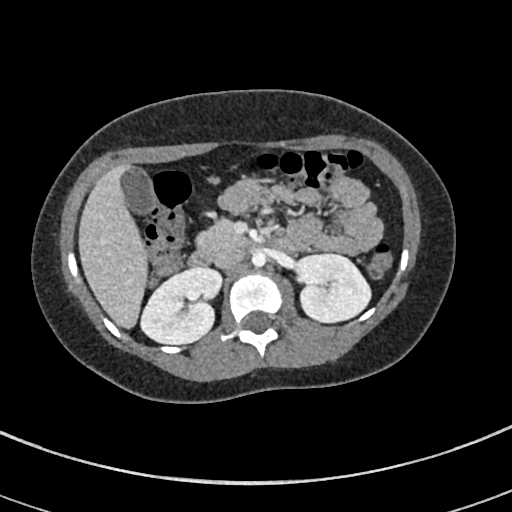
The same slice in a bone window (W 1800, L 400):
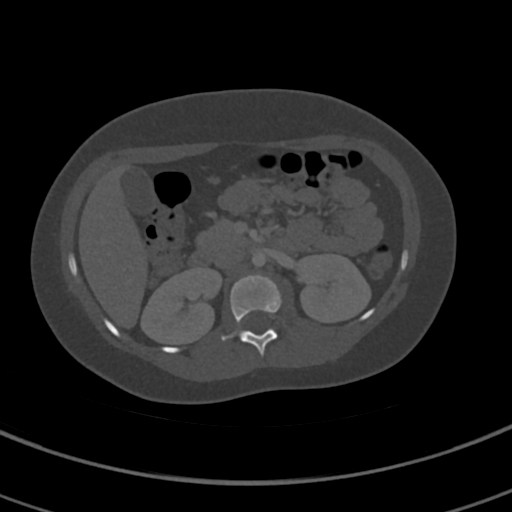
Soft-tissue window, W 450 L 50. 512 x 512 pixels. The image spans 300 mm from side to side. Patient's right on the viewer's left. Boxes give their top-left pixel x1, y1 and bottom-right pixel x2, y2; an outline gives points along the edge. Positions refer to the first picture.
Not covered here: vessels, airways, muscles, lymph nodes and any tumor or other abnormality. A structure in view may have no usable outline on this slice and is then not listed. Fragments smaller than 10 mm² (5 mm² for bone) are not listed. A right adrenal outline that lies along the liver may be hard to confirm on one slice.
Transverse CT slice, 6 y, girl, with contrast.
Outlined structures:
- Spinal canal: x1=244 y1=310 x2=270 y2=333
- Liver: outline [125, 163, 127, 165, 117, 173, 116, 186, 146, 260, 145, 286, 132, 328, 116, 323, 94, 295, 84, 275, 78, 244, 82, 213, 94, 186, 106, 172]
- Gallbladder: x1=118 y1=165 x2=153 y2=215
- Pancreas: outline [224, 217, 232, 222, 233, 230, 237, 234, 246, 236, 249, 239, 250, 244, 244, 247, 238, 247, 221, 242, 206, 247, 196, 247, 194, 242, 196, 235, 199, 232, 209, 228, 219, 219]
- Duodenum: outline [277, 235, 288, 235, 293, 237, 297, 243, 297, 251, 294, 254, 288, 254, 271, 247, 260, 246, 252, 248, 248, 254, 234, 252, 220, 253, 207, 266, 190, 266, 187, 262, 190, 255, 196, 249, 209, 248, 219, 244, 224, 244, 235, 248, 246, 248, 254, 243, 264, 244]
- Small intestine: outline [343, 176, 356, 178, 369, 188, 371, 192, 366, 200, 375, 204, 376, 215, 383, 223, 380, 240, 369, 250, 354, 256, 336, 251, 300, 253, 297, 239, 286, 232, 289, 220, 310, 211, 326, 226, 341, 205, 334, 199, 323, 200, 314, 207, 275, 200, 269, 205, 253, 206, 242, 215, 235, 215, 217, 203, 221, 192, 242, 178, 252, 178, 266, 186, 283, 184, 293, 190, 311, 188, 325, 196]
- Large intestine: outline [170, 168, 181, 169, 188, 173, 194, 188, 193, 194, 183, 208, 185, 237, 181, 256, 184, 266, 149, 290, 147, 284, 151, 262, 142, 237, 141, 220, 155, 207, 151, 175, 158, 170]; outline [349, 148, 361, 151, 365, 160, 360, 166, 337, 178, 328, 191, 308, 186, 292, 187, 284, 181, 276, 170, 262, 172, 252, 162, 253, 157, 262, 152, 322, 150, 344, 153]; x1=366 y1=242 x2=393 y2=280
- Right kidney: outline [191, 268, 210, 268, 221, 275, 221, 288, 207, 301, 215, 312, 213, 325, 204, 336, 188, 344, 169, 345, 154, 341, 140, 327, 140, 319, 150, 296, 170, 277]
- Left kidney: outline [321, 253, 334, 253, 348, 258, 371, 290, 371, 297, 366, 306, 349, 319, 321, 322, 308, 316, 302, 308, 300, 292, 306, 284, 296, 280, 295, 263, 304, 256]
- Bones: x1=68 y1=254 x2=77 y2=275; x1=104 y1=319 x2=120 y2=336; x1=162 y1=346 x2=179 y2=353; x1=221 y1=332 x2=235 y2=340; x1=230 y1=276 x2=281 y2=322; outline [270, 328, 277, 334, 277, 337, 275, 339, 272, 339, 265, 345, 263, 355, 260, 354, 258, 349, 254, 345, 248, 342, 243, 342, 239, 336, 239, 332, 241, 330, 249, 330, 257, 335, 260, 335]; x1=360 y1=308 x2=374 y2=320; x1=401 y1=250 x2=408 y2=269
- Skin surface: outline [259, 88, 312, 92, 347, 102, 390, 126, 421, 153, 441, 179, 453, 209, 455, 258, 449, 285, 433, 320, 411, 350, 394, 364, 367, 377, 326, 387, 262, 391, 209, 403, 169, 403, 140, 397, 82, 364, 63, 346, 48, 324, 36, 297, 31, 270, 32, 241, 40, 210, 69, 159, 96, 131, 117, 117, 169, 98]